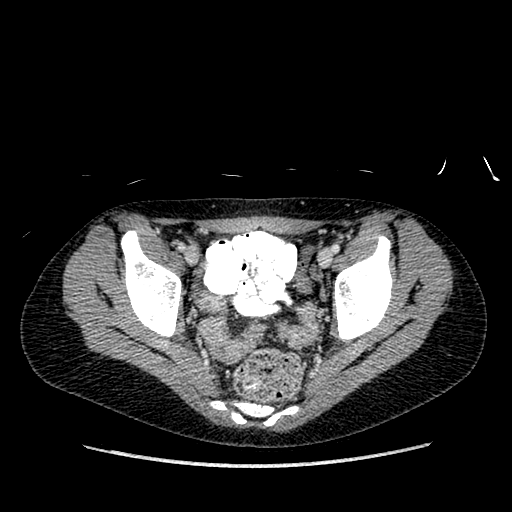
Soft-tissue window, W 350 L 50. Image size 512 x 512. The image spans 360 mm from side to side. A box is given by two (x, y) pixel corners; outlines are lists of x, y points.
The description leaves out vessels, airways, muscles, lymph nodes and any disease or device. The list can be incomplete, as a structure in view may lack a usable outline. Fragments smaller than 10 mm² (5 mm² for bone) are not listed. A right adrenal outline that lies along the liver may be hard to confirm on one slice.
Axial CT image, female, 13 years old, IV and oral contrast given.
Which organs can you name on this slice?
Large bowel, small bowel and rectum.
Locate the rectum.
Outline (260, 348) (277, 348) (299, 357) (302, 365) (302, 378) (297, 390) (291, 396) (277, 401) (260, 401) (244, 397) (234, 389) (233, 376) (236, 369) (252, 352); area 15.0 cm².
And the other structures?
Large bowel: outline (200, 292) (220, 296) (227, 302) (224, 318) (227, 329) (232, 336) (240, 334) (250, 323) (265, 326) (259, 344) (238, 362) (230, 365) (222, 363) (208, 351) (200, 331) (200, 320) (205, 314) (196, 301) (196, 296); (277, 300)-(318, 348); (295, 245)-(316, 294); area 22.6 cm²
Small bowel: outline (249, 231) (262, 231) (283, 238) (293, 244) (297, 252) (296, 266) (287, 283) (290, 302) (287, 305) (281, 303) (273, 312) (263, 316) (242, 313) (235, 307) (232, 295) (218, 295) (204, 282) (204, 273) (209, 265) (206, 259) (208, 247) (215, 240) (230, 239); area 30.0 cm²
Bone: outline (130, 230) (136, 233) (143, 254) (149, 260) (175, 274) (181, 283) (176, 326) (169, 336) (159, 334) (144, 325) (131, 306) (125, 284) (125, 257) (121, 246) (122, 238); (211, 401)-(225, 410); (231, 413)-(246, 424); (235, 403)-(273, 416); outline (293, 406) (296, 406) (298, 409) (295, 413) (281, 415) (270, 426) (264, 424) (264, 422) (273, 415); outline (380, 236) (385, 237) (390, 243) (388, 258) (392, 280) (390, 300) (375, 327) (350, 339) (341, 338) (337, 329) (334, 297) (336, 278) (346, 268) (371, 256)
Body surface (skin): outline (300, 196) (384, 202) (425, 218) (449, 238) (475, 276) (487, 316) (481, 354) (466, 377) (431, 401) (360, 433) (315, 445) (261, 451) (207, 443) (130, 419) (49, 385) (29, 365) (20, 339) (20, 321) (26, 300) (51, 258) (100, 213) (142, 200)